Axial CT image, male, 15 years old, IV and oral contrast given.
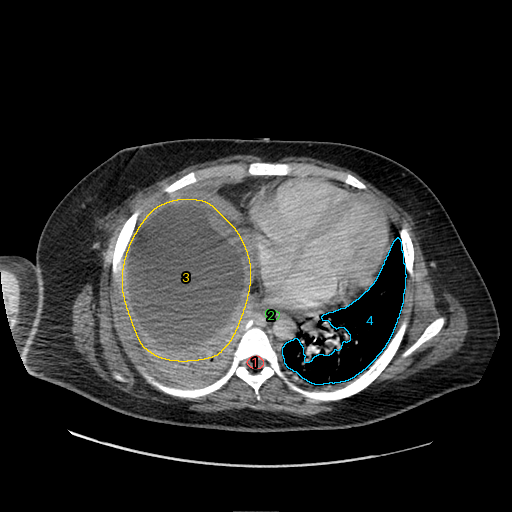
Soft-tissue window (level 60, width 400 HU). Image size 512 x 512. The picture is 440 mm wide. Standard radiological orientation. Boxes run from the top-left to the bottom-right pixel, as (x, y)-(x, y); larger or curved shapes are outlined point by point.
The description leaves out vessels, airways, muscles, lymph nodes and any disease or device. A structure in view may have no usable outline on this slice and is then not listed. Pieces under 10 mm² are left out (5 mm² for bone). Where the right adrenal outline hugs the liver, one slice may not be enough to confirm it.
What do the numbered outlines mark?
1: vertebral canal
2: esophagus
3: liver
4: left lung
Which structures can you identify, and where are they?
[{"structure": "liver", "location": ["outline (177, 199) (202, 200) (212, 205) (239, 234) (250, 263) (249, 291) (235, 333) (217, 355) (198, 360) (169, 360) (144, 348) (132, 325) (122, 292) (124, 259) (138, 227) (154, 208)"]},
{"structure": "vertebral canal", "location": ["(246, 355)-(263, 368)"]},
{"structure": "heart", "location": ["outline (308, 177) (320, 178) (353, 194) (369, 194) (385, 211) (389, 236) (379, 268) (359, 296) (328, 311) (295, 315) (274, 307) (264, 295) (248, 202) (270, 182)"]},
{"structure": "esophagus", "location": ["(265, 309)-(279, 321)"]},
{"structure": "left lung", "location": ["outline (397, 237) (401, 241) (405, 264) (405, 289) (399, 317) (382, 351) (361, 372) (340, 382) (314, 384) (288, 368) (282, 347) (294, 338) (303, 347) (305, 362) (318, 354) (328, 355) (334, 349) (338, 350) (343, 341) (350, 339) (343, 327) (336, 329) (321, 316) (344, 308) (369, 288)"]},
{"structure": "bone", "location": ["outline (136, 213) (137, 215) (132, 233) (118, 264) (120, 267) (116, 271) (114, 271) (113, 251) (118, 236) (124, 224)", "outline (250, 320) (252, 320) (252, 323) (248, 329) (258, 328) (267, 337) (277, 358) (277, 364) (281, 374) (279, 375) (274, 371) (259, 386) (257, 393) (252, 386) (239, 377) (234, 371) (217, 389) (195, 397) (185, 397) (168, 393) (153, 383) (155, 382) (167, 388) (195, 390) (210, 386) (220, 380) (230, 370) (234, 361) (235, 352) (242, 336) (247, 331) (246, 325) with a hole (254, 354) (267, 359) (272, 365) (270, 368) (266, 366) (256, 376) (250, 375) (244, 367) (237, 366) (237, 363) (241, 359)", "outline (191, 173) (193, 173) (195, 181) (171, 192) (166, 190) (173, 183)", "(249, 163)-(288, 175)", "outline (404, 324) (405, 328) (399, 345) (391, 359) (380, 373) (370, 383) (359, 391) (339, 399) (321, 400) (309, 397) (292, 387) (294, 386) (304, 392) (327, 393) (334, 392) (348, 386) (363, 375) (376, 362) (387, 349)", "outline (348, 175) (355, 178) (363, 184) (364, 187) (360, 188) (346, 182)", "outline (402, 230) (405, 230) (407, 232) (413, 247) (414, 258) (411, 267) (411, 272) (408, 270) (406, 266) (401, 237)", "outline (439, 319) (443, 320) (443, 323) (439, 330) (407, 355) (404, 355) (422, 336) (426, 329) (432, 323)"]},
{"structure": "body surface (skin)", "location": ["outline (191, 138) (337, 142) (385, 156) (421, 179) (449, 216) (489, 292) (497, 315) (497, 339) (477, 381) (370, 425) (325, 431) (244, 433) (137, 419) (32, 375) (16, 345) (2, 297) (1, 255) (31, 258) (46, 222) (60, 201) (87, 174) (117, 152) (134, 146)"]}]